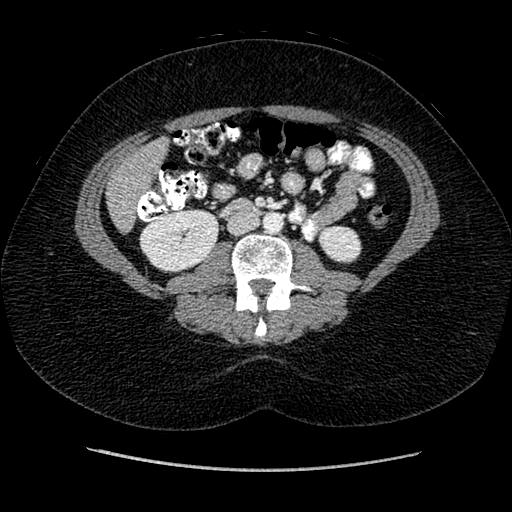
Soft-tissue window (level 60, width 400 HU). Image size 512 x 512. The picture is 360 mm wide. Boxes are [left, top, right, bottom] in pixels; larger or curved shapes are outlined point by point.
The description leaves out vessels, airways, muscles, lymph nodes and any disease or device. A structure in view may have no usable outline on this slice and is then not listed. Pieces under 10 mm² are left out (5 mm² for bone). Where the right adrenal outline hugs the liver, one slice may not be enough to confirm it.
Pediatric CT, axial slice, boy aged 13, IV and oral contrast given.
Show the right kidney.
Outline 186,210 202,210 212,214 218,225 217,237 208,254 195,265 179,271 165,271 147,258 140,246 140,235 143,229 154,220.
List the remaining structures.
Liver: outline 163,136 169,139 167,152 158,165 152,182 137,200 135,219 131,228 126,233 122,233 116,228 106,203 105,192 108,179 117,166 134,150
Duodenum: outline 238,198 245,198 249,200 258,210 262,211 263,213 260,215 248,209 240,209 231,215 223,218 221,218 217,214 217,212 220,209
Small intestine: [211, 182, 236, 202]; [236, 153, 264, 179]; [279, 170, 305, 195]; outline 340,140 352,146 364,146 370,151 374,170 369,175 375,181 375,193 365,199 357,191 356,206 338,220 324,226 314,241 310,242 304,238 301,228 287,218 294,207 294,198 305,204 307,212 311,214 336,193 335,185 349,166 327,165 320,172 313,172 307,167 304,154 311,148 317,148 325,153 334,148
Large intestine: outline 167,160 176,162 184,171 193,169 206,170 209,174 209,180 205,196 201,199 192,197 181,209 165,213 149,221 143,221 138,215 139,200 145,192 157,184 158,169; [172, 120, 241, 165]; outline 263,115 319,124 335,132 337,141 333,147 326,149 319,145 309,147 303,150 296,158 289,158 281,153 270,157 260,150 259,139 247,127 249,118; [364, 203, 393, 229]
Left kidney: [319, 226, 360, 262]
Skeleton: outline 251,235 279,238 287,244 290,250 290,281 296,286 305,286 308,289 299,287 291,289 287,309 269,310 267,308 267,299 276,283 264,277 251,279 247,283 252,294 257,298 257,310 236,309 238,289 232,255 237,244; [255, 319, 266, 336]
Outer skin contour: outline 256,37 323,44 358,56 380,68 436,116 477,170 510,225 510,294 491,354 482,373 468,389 430,413 381,427 338,429 262,410 207,431 144,431 114,423 70,403 45,383 20,353 1,294 1,251 46,160 66,131 106,87 162,54 220,40